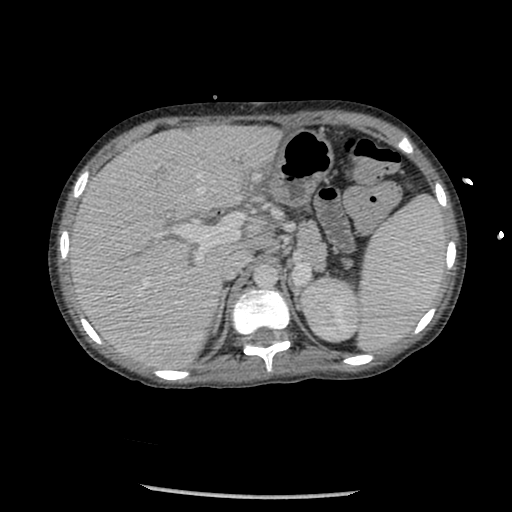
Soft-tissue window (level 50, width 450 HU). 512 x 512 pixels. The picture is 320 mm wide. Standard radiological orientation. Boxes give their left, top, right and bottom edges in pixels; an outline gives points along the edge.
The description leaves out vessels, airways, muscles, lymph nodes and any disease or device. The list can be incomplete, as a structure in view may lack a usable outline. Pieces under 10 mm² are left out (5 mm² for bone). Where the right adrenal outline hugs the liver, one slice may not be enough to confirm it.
Axial CT image, 12-year-old boy, with intravenous and oral contrast.
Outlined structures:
Spinal canal: left=253, top=326, right=275, bottom=345. The liver is at outline (208, 125) (274, 127) (281, 133) (268, 163) (243, 169) (247, 193) (241, 199) (175, 219) (165, 226) (159, 237) (189, 243) (194, 250) (194, 258) (209, 249) (242, 242) (259, 227) (264, 230) (267, 241) (258, 247) (234, 251) (225, 258) (221, 288) (195, 358) (180, 368) (154, 366) (132, 359) (115, 348) (85, 314) (74, 289) (70, 266) (76, 215) (94, 177) (124, 150) (159, 132); about 123.2 cm² on this slice. The spleen is at outline (421, 193) (431, 195) (443, 215) (445, 262) (439, 288) (426, 312) (409, 330) (385, 345) (364, 350) (358, 345) (357, 338) (360, 325) (359, 285) (368, 241) (386, 219); about 38.5 cm² on this slice. The stomach is at outline (294, 128) (309, 129) (320, 133) (326, 140) (333, 157) (331, 169) (314, 189) (308, 201) (301, 206) (279, 200) (270, 189) (270, 175) (280, 145) (285, 134); about 14.1 cm² on this slice. Pancreas: left=297, top=219, right=327, bottom=271; left=340, top=257, right=353, bottom=269; about 5.1 cm² on this slice. The small intestine is at outline (325, 186) (333, 186) (340, 191) (339, 200) (341, 208) (349, 220) (356, 247) (356, 250) (352, 253) (339, 251) (333, 247) (318, 222) (314, 209) (313, 197) (320, 188); about 7.0 cm² on this slice. Large intestine: outline (353, 135) (372, 138) (397, 150) (402, 156) (399, 169) (388, 176) (390, 180) (401, 185) (402, 196) (388, 215) (363, 237) (356, 233) (342, 202) (342, 192) (349, 186) (352, 175) (352, 163) (342, 150) (342, 146) (346, 139); about 17.2 cm² on this slice. Right adrenal gland at outline (230, 282) (233, 283) (223, 307) (219, 332) (217, 337) (213, 341) (211, 341) (211, 333) (220, 295) (225, 286); about 1.7 cm² on this slice. Left adrenal gland: left=288, top=274, right=299, bottom=312. Left kidney at outline (321, 278) (340, 280) (347, 284) (355, 295) (358, 310) (357, 326) (348, 337) (340, 341) (327, 340) (317, 334) (311, 327) (302, 306) (301, 295) (303, 291) (312, 282); about 11.2 cm² on this slice. Skeleton: left=60, top=232, right=69, bottom=257; left=74, top=172, right=87, bottom=197; left=81, top=319, right=101, bottom=343; left=156, top=369, right=187, bottom=380; left=234, top=289, right=289, bottom=333; outline (283, 341) (288, 341) (290, 344) (285, 350) (278, 351) (272, 356) (271, 368) (269, 370) (266, 366) (266, 362) (262, 357) (258, 355) (248, 355) (244, 352) (245, 347) (248, 345) (266, 348) (277, 342); left=344, top=355, right=371, bottom=365; left=398, top=138, right=411, bottom=152; left=415, top=309, right=434, bottom=333; left=435, top=184, right=446, bottom=205; left=446, top=242, right=455, bottom=267. Outer skin contour: outline (210, 100) (358, 102) (391, 114) (421, 139) (456, 188) (467, 237) (465, 271) (459, 295) (449, 318) (433, 339) (393, 367) (368, 377) (188, 389) (140, 383) (104, 366) (83, 348) (56, 303) (48, 269) (52, 219) (68, 178) (92, 146) (120, 122) (155, 108).